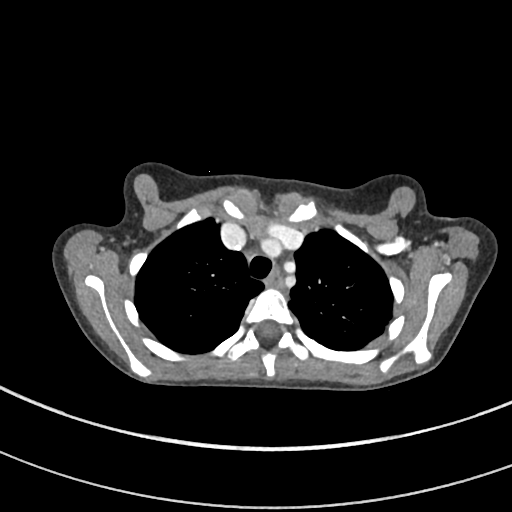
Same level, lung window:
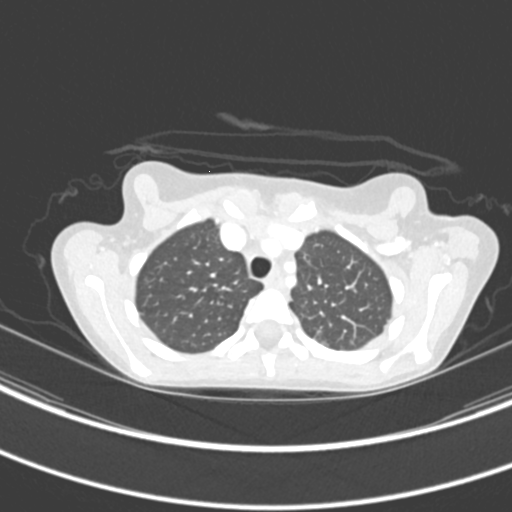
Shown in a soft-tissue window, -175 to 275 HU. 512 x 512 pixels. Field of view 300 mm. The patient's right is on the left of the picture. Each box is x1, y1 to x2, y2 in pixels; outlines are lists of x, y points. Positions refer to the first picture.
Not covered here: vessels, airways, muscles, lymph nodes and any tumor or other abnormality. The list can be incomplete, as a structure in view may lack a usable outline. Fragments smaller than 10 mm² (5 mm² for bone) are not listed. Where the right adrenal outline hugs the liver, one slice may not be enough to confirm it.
Axial CT image, 9 y, female, with contrast.
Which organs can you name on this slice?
Spinal canal, right lung, left lung and esophagus.
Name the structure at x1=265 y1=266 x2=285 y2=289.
Esophagus.
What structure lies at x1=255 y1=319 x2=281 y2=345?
Spinal canal.
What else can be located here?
- Right lung: outline [208, 218, 218, 225, 219, 238, 228, 250, 241, 253, 248, 264, 257, 256, 266, 258, 271, 267, 260, 280, 262, 289, 247, 302, 234, 333, 208, 351, 183, 353, 160, 341, 141, 319, 134, 302, 136, 278, 150, 253, 161, 242, 176, 231]; about 41.0 cm² on this slice
- Left lung: outline [322, 229, 334, 231, 374, 260, 383, 270, 391, 290, 391, 317, 379, 335, 358, 349, 332, 349, 308, 336, 288, 305, 290, 290, 296, 283, 294, 253, 307, 235]; about 31.9 cm² on this slice
- Skeleton: outline [89, 275, 93, 275, 102, 281, 104, 288, 104, 299, 109, 316, 119, 335, 129, 350, 135, 358, 149, 370, 150, 373, 148, 375, 140, 375, 132, 369, 128, 354, 108, 321, 102, 305, 100, 295, 94, 288, 85, 283, 85, 279]; x1=124 y1=300 x2=138 y2=325; x1=129 y1=253 x2=146 y2=275; outline [144, 338, 153, 340, 161, 344, 174, 352, 182, 359, 168, 360, 160, 357, 143, 342]; x1=177 y1=209 x2=200 y2=227; outline [240, 327, 243, 328, 243, 333, 235, 343, 238, 344, 242, 342, 245, 339, 248, 331, 251, 330, 258, 343, 258, 346, 255, 349, 247, 350, 234, 360, 228, 356, 228, 354, 231, 354, 231, 352, 228, 349, 220, 356, 214, 354, 214, 350, 222, 342, 235, 334]; x1=223 y1=200 x2=243 y2=218; x1=246 y1=289 x2=292 y2=323; x1=262 y1=354 x2=275 y2=376; outline [297, 330, 300, 330, 304, 335, 318, 344, 337, 352, 354, 352, 363, 350, 377, 350, 377, 352, 371, 359, 361, 364, 324, 359, 315, 356, 309, 350, 307, 351, 306, 358, 301, 359, 293, 352, 289, 346, 280, 347, 278, 345, 282, 336, 286, 332, 288, 332, 295, 344, 303, 346, 304, 344, 298, 337]; x1=289 y1=202 x2=316 y2=221; outline [337, 225, 341, 226, 365, 244, 367, 251, 365, 251, 358, 245, 340, 234, 336, 229]; x1=380 y1=356 x2=396 y2=372; x1=389 y1=316 x2=404 y2=339; x1=390 y1=277 x2=404 y2=302; outline [444, 273, 449, 273, 451, 275, 451, 279, 440, 290, 434, 306, 432, 318, 428, 325, 426, 334, 426, 348, 430, 356, 427, 360, 418, 363, 415, 360, 415, 353, 412, 350, 404, 351, 404, 349, 415, 338, 425, 321, 427, 315, 428, 286, 430, 279, 432, 276, 436, 274]
- Outer skin contour: outline [146, 163, 164, 164, 191, 174, 247, 174, 340, 188, 386, 175, 407, 176, 419, 185, 429, 207, 437, 214, 472, 218, 483, 224, 495, 239, 495, 261, 444, 357, 433, 369, 408, 381, 366, 391, 143, 383, 114, 366, 81, 330, 60, 289, 52, 257, 56, 241, 72, 226, 115, 222, 123, 211, 126, 178, 133, 169]